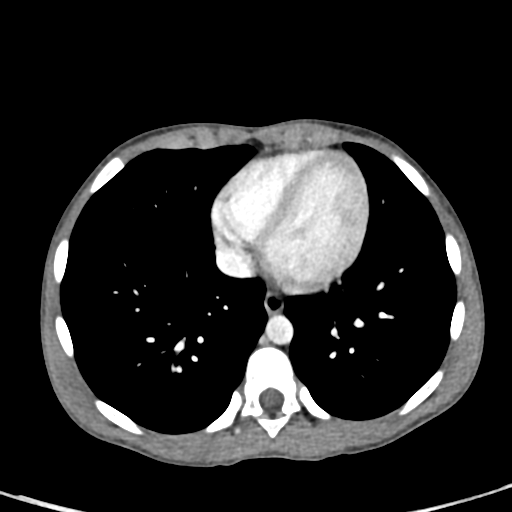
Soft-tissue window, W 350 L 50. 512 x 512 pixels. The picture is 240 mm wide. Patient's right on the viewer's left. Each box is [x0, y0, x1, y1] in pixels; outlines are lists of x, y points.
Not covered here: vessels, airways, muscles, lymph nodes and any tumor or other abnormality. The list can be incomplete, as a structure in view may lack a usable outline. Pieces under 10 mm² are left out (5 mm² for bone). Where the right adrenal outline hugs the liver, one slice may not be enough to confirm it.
Axial CT, 6 y, female, with contrast.
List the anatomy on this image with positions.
Right lung: outline 222,146 250,146 253,154 228,177 211,201 209,228 215,266 229,278 259,280 265,288 262,303 267,318 247,356 241,380 231,392 224,410 199,429 166,433 141,425 101,399 78,366 60,297 70,238 88,201 135,158 152,150 212,150 with a hole 184,335 187,338 186,348 174,358 171,349 with a hole 172,360 182,365 180,374 169,371. The heart is at outline 294,148 345,152 363,178 368,217 361,245 349,265 319,289 288,294 258,273 242,278 219,269 211,209 223,187 253,158 266,152. The spinal canal is at outline 268,388 277,389 283,394 283,402 281,406 276,410 267,410 260,405 259,396 264,390. Esophagus at [264, 290, 283, 314]. Left lung at outline 349,142 366,146 392,162 429,203 443,233 445,255 455,283 449,340 437,368 400,405 366,419 333,415 314,400 292,364 290,345 294,324 284,311 289,298 329,298 330,291 334,289 345,294 344,278 362,253 370,223 370,194 361,167 345,147 with a hole 381,309 396,318 379,320 377,313 with a hole 357,315 366,323 363,328 355,328 351,324 with a hole 334,320 340,334 338,340 329,334. Bones: [54, 240, 67, 281]; [56, 317, 72, 355]; [91, 158, 123, 191]; outline 98,401 110,406 126,416 140,431 140,433 129,431 108,419 98,409 96,404 96,402; outline 235,392 239,394 241,403 231,423 220,429 208,431 207,428 227,409 232,399 232,396; outline 266,347 279,350 287,358 292,372 292,379 295,383 295,399 299,406 299,409 289,415 286,422 273,437 270,436 259,420 276,420 286,415 282,411 284,395 278,389 267,387 259,393 258,402 262,412 258,416 242,414 246,403 244,388 247,381 246,373 250,357 256,351; [299, 387, 328, 418]; outline 395,157 406,162 420,175 428,189 428,192 426,194 423,193 404,173 395,161; outline 438,372 441,372 442,375 441,379 435,388 416,406 405,413 401,413 410,398; [446, 236, 461, 273]; [451, 302, 464, 339]. Skin surface: outline 294,119 340,122 384,138 407,155 447,201 469,242 483,300 483,348 471,383 449,408 390,443 358,454 317,461 262,459 209,469 180,469 91,435 69,416 57,398 46,370 40,333 46,259 68,208 110,153 146,132 189,123 260,126.